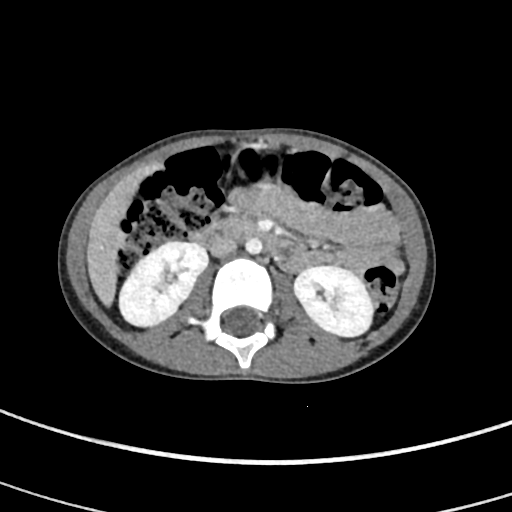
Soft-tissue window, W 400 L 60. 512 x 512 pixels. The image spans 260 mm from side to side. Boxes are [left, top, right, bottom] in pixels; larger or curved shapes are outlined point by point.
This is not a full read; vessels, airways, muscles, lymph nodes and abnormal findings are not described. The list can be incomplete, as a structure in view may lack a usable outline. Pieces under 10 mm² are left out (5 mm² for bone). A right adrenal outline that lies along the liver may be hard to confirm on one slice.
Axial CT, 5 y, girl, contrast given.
Outlined structures:
[{"structure": "spinal canal", "location": ["[226, 307, 256, 335]"]},
{"structure": "liver", "location": ["outline 153,163 161,164 162,167 153,170 139,182 119,224 121,240 116,255 114,292 110,304 106,305 94,289 88,266 87,250 92,221 104,198 121,179"]},
{"structure": "stomach", "location": ["[237, 146, 282, 184]"]},
{"structure": "pancreas", "location": ["[237, 220, 256, 229]"]},
{"structure": "duodenum", "location": ["outline 218,222 228,222 244,230 272,234 292,242 298,247 304,258 303,267 294,273 279,268 276,264 275,257 256,236 249,237 243,241 238,241 231,237 220,235 213,240 210,246 202,245 199,242 200,237"]},
{"structure": "small intestine", "location": ["outline 274,183 287,186 303,203 316,204 334,214 348,214 359,208 379,205 389,208 399,226 398,243 403,271 398,274 381,262 364,268 360,273 334,264 306,266 306,251 334,253 344,246 302,233 277,219 240,217 228,200 228,195 238,187"]},
{"structure": "large intestine", "location": ["outline 201,146 214,146 231,154 231,164 225,177 226,199 219,216 192,232 186,240 169,240 155,247 133,266 123,283 118,284 118,255 123,240 121,224 141,182 164,169 166,157", "outline 309,149 344,157 355,163 382,186 384,195 381,202 372,206 359,206 349,212 334,212 316,202 303,201 281,180 284,165 282,154", "[362, 264, 400, 315]"]},
{"structure": "right kidney", "location": ["outline 176,241 203,247 208,259 206,266 195,278 188,296 169,317 150,327 128,322 120,311 119,294 129,274 141,259 161,245"]},
{"structure": "left kidney", "location": ["outline 317,266 343,268 355,274 362,282 373,309 369,327 363,333 352,337 336,335 317,325 308,316 294,292 294,281 302,271"]},
{"structure": "bones", "location": ["outline 234,260 244,260 263,267 271,285 271,301 265,311 241,304 225,309 219,315 221,331 238,339 249,337 256,332 262,333 269,323 273,326 273,336 269,337 266,343 253,354 246,368 240,366 237,357 231,351 219,345 214,339 208,339 203,325 212,314 214,283 219,270"]},
{"structure": "skin surface", "location": ["outline 270,127 308,130 341,140 382,163 415,194 433,237 435,278 427,308 414,330 375,363 343,377 313,383 178,378 144,369 109,351 77,321 64,298 58,275 60,236 79,196 111,167 163,138 197,130"]}]